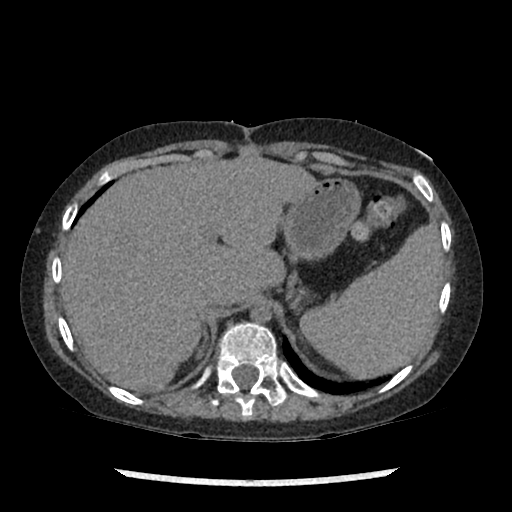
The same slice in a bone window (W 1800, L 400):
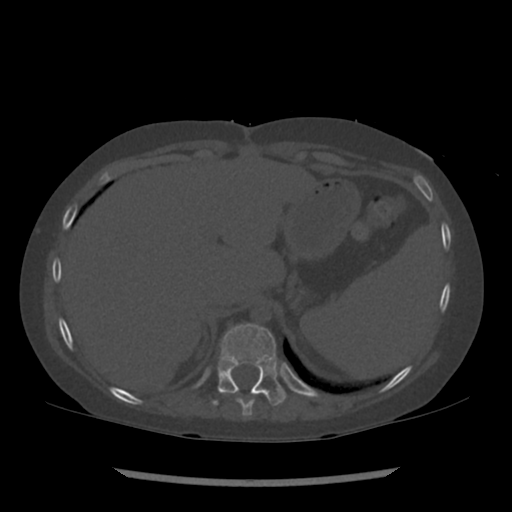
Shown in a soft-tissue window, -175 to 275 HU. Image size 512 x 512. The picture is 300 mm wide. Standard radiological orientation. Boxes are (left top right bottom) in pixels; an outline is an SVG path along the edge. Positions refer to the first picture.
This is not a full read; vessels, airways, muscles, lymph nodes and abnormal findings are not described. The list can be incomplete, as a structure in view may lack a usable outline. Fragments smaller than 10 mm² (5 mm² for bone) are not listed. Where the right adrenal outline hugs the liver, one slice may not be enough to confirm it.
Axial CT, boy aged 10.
Outlined structures:
- Vertebral canal: (232 364 257 388)
- Liver: outline M241 157L294 165L314 179L293 199L281 205L270 249L279 255L283 263V279L277 285L241 301L200 309L196 315L200 333L195 347L162 385L139 388L114 381L85 350L65 304V255L77 223L105 191L130 174L163 166Z
- Spleen: outline M427 224H432L437 231L443 267L435 308L423 341L408 361L391 371L368 378L347 374L312 346L300 328V319L314 308L335 302L355 280L390 259L414 231Z
- Stomach: outline M328 178L351 181L360 193L359 208L341 241L330 254L314 260L302 259L294 255L287 245L284 233L286 214L298 196L314 184Z
- Pancreas: (294 280 316 304)
- Large bowel: outline M398 192H401L404 196L406 200V208L397 215L396 226L390 230H375L365 241L361 242L355 240L350 235V229L352 224L364 213L373 195L386 194L392 196Z
- Right adrenal: (194 327 208 359)
- Left adrenal: (297 329 307 350)
- Bone: (52 259 61 281); (58 318 72 349); (62 205 76 229); (110 387 141 403); (197 371 208 386); (212 401 217 404); outline M246 324L264 328L271 334L275 344L274 360L277 371L275 378L285 393V397L273 406L263 393H251L252 387L258 380L259 369L249 362L239 363L231 370V377L238 387L236 392L224 393L218 390V367L224 336L231 328Z; (237 398 253 415); outline M283 363L286 364L291 372L299 380L312 389L317 395L307 396L295 392L291 389L280 374V368Z; outline M408 366H410L411 368L401 380L393 386L381 391L396 374Z; (414 176 432 200); (439 284 449 311); (441 223 450 248)
- Body surface (skin): outline M291 118H334L379 130L424 153L452 186L473 228L483 276L479 322L456 369L429 401L410 413L361 431L302 441H224L195 435H174L110 421L88 412L45 369L22 320L20 281L24 256L34 227L54 192L99 148L142 126L185 120H216L255 126Z